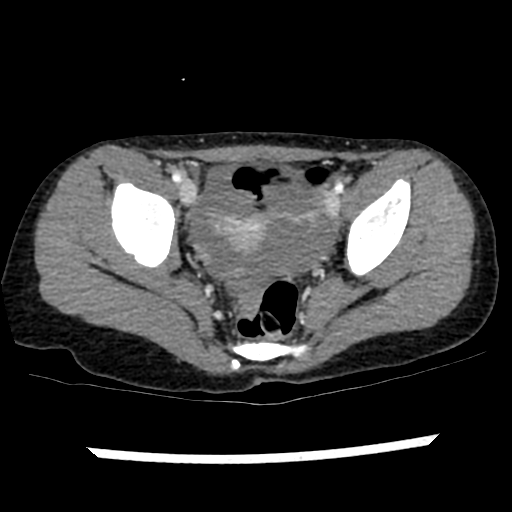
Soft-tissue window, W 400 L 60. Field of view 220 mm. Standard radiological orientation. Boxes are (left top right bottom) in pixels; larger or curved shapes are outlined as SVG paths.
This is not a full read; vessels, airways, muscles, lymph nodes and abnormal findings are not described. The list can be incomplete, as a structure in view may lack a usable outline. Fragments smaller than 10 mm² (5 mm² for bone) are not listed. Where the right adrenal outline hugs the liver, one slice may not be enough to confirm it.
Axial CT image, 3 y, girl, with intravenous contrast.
Anatomy:
[{"structure": "large bowel", "location": ["(229 164 295 204)", "(302 165 331 187)"]},
{"structure": "bladder", "location": ["outline M219 165H227L230 167L227 177L229 188L234 193L246 198L249 202L250 209L246 215H235L218 209H209L197 213L192 212L193 203L203 189L209 170L214 166Z", "(270 179 313 213)"]},
{"structure": "rectum", "location": ["outline M277 278H288L299 286L297 317L292 333L280 340L251 339L239 335L236 331L239 299L256 292Z"]},
{"structure": "uterus with cervix", "location": ["(223 216 265 253)"]},
{"structure": "bone", "location": ["outline M121 183H130L138 189L161 196L171 206L174 227L170 247L165 258L156 266L150 267L139 263L116 238L112 227L111 208L116 188Z", "(233 342 305 360)", "outline M399 179L407 182L410 189L408 218L401 237L380 263L363 274H357L352 271L347 258L351 225L370 204L381 197Z"]},
{"structure": "body surface (skin)", "location": ["outline M222 131L406 139L427 145L452 160L476 186L493 225L498 283L493 306L485 322L457 347L415 363L317 383L269 385L234 394L167 392L126 385L91 374L62 352L30 347L21 342L1 303L4 299L1 265L28 203L46 176L73 154L105 140Z"]}]